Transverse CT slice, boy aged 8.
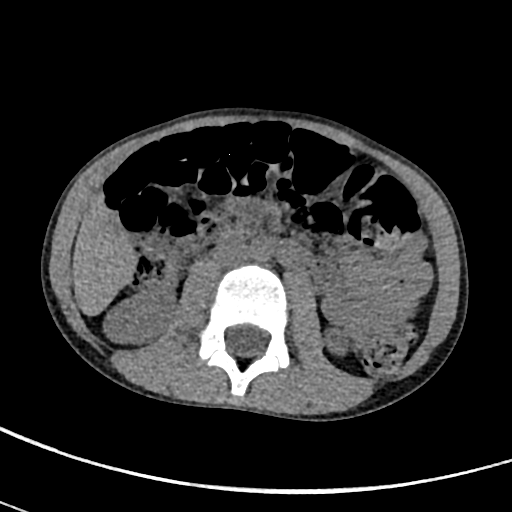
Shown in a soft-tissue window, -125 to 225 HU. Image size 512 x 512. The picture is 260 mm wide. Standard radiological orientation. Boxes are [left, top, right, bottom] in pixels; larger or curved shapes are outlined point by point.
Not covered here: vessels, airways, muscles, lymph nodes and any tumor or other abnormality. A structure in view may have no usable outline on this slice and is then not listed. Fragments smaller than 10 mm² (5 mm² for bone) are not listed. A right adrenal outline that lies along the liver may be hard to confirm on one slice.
On this slice:
Liver at outline 96,193 131,252 132,267 126,282 109,304 99,313 89,316 80,311 74,297 72,254 82,217; 12.8 cm². Small intestine: outline 244,119 278,119 306,126 351,146 379,168 348,206 327,197 318,197 293,208 288,214 288,222 297,232 310,238 332,238 381,252 405,248 425,231 428,246 423,258 430,263 434,279 410,320 392,331 373,335 353,351 348,334 323,315 316,284 303,269 289,269 265,259 223,263 204,256 198,256 186,265 178,253 166,249 144,247 137,253 133,252 98,192 108,172 134,149 158,136 201,124 with a hole 171,200 178,202 188,216 171,226 159,226 156,223 157,212; 97.2 cm². The large intestine is at [126, 249, 183, 292]; [157, 202, 187, 226]; outline 382,171 400,179 421,208 421,233 407,245 379,250 338,237 312,236 290,222 290,215 295,209 316,200 327,199 350,207 357,195; [358, 323, 419, 378]; 27.8 cm². Right kidney: outline 164,286 173,289 175,308 162,333 149,341 138,344 117,343 108,338 103,324 107,314 116,305 141,291; 7.9 cm². The left kidney is at [324, 327, 348, 355]; 1.5 cm². The bones are at outline 245,266 257,266 269,271 283,288 283,342 288,363 275,371 258,374 248,382 243,394 237,395 232,393 232,382 227,372 217,365 209,365 210,359 203,359 200,349 202,335 211,321 220,283 228,273 with a hole 244,321 267,329 272,339 266,354 241,373 224,351 223,330 228,325. Skin surface: outline 220,108 304,113 338,122 401,154 426,172 443,191 463,237 468,275 467,309 463,327 450,354 419,388 371,413 329,421 295,420 234,409 182,405 146,397 119,385 89,365 64,338 45,300 41,255 50,217 67,184 90,159 123,138 188,114.